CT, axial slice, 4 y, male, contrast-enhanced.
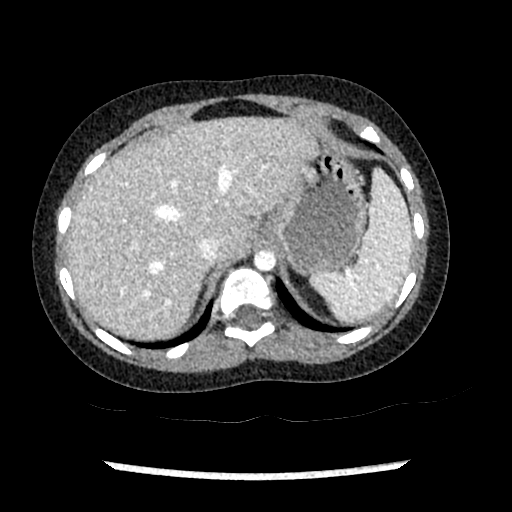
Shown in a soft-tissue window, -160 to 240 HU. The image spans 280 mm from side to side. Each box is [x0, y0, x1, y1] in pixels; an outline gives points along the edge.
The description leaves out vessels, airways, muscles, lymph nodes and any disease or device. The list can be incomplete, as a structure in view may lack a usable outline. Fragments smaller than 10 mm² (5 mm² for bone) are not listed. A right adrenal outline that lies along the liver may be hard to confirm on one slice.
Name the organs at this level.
Liver, right lung, spinal canal, left lung, stomach and spleen.
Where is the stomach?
Outline 319,152 335,153 355,169 363,193 365,222 355,248 345,262 335,268 303,275 288,259 282,232 300,170 313,154.
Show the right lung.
Outline 204,315 206,316 206,321 202,329 195,336 185,340 178,341 188,333 201,320.
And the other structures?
Liver: outline 232,117 294,118 312,134 318,148 299,168 284,200 253,222 252,234 239,253 215,264 206,273 189,318 180,328 146,340 125,337 105,329 78,299 68,265 68,227 82,186 98,169 146,132
Spinal canal: [238, 304, 260, 327]
Left lung: outline 278,281 281,282 283,287 301,311 312,320 323,327 326,327 324,329 315,329 299,321 290,312 290,310 280,298 278,290 276,288
Spleen: outline 376,167 391,179 407,207 411,229 409,258 400,287 380,309 361,321 343,322 335,317 308,278 316,272 343,272 357,263 362,239 370,223 372,179
Bones: [58, 207, 71, 233]; [59, 268, 74, 298]; [85, 153, 105, 174]; outline 97,329 101,329 114,337 131,352 128,354 123,353 107,344 98,337 95,331; [167, 343, 188, 358]; [220, 269, 270, 316]; outline 268,322 274,327 273,331 261,337 252,345 249,345 239,338 231,337 225,334 225,331 228,327 239,328 250,332 257,330; [338, 327, 370, 343]; [360, 126, 379, 142]; [396, 273, 415, 306]; [400, 168, 413, 189]; [413, 213, 424, 237]
Skin surface: outline 278,74 319,74 359,84 383,99 419,142 439,183 449,229 447,274 431,320 419,338 400,356 370,373 341,381 255,381 207,391 165,393 135,389 100,375 82,362 56,332 40,300 34,276 34,220 44,184 59,151 88,115 132,90 177,80 237,80